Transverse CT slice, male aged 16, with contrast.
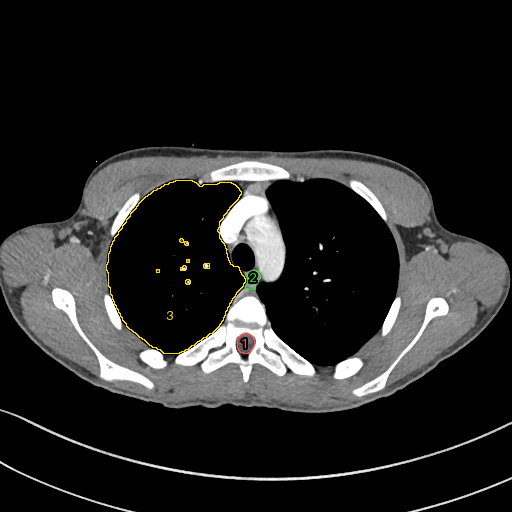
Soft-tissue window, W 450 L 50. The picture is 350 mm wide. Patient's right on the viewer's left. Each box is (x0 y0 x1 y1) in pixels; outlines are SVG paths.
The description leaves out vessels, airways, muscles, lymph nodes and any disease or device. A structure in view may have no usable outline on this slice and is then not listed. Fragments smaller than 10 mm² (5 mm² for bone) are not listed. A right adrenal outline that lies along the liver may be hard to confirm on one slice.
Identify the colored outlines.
1: spinal canal
2: esophagus
3: right lung
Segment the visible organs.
- Spinal canal: outline M244 333L250 334L254 339V345L250 352L248 353L240 352L237 348V339L241 334Z
- Right lung: outline M175 180H192L200 186L231 182L239 188L241 194L223 216L217 230L230 263L239 267L245 282L212 333L184 351L163 353L129 329L122 320L110 294L106 264L114 237L138 203L153 190Z; 81.4 cm²
- Left lung: outline M319 178L342 184L378 214L393 237L399 261L395 295L380 327L354 353L328 365L309 361L276 334L258 294L259 284L275 282L286 263V244L267 190L280 180L304 182Z; 88.3 cm²
- Thymus: outline M257 181L271 182L264 190L263 195L243 194L248 185Z; 1.3 cm²
- Esophagus: outline M253 270L258 271L260 278L255 285L254 289L245 288L247 283L246 274Z; 1.1 cm²
- Bones: outline M55 288L66 290L73 297L78 325L92 345L111 362L136 372L148 379L152 383V387L149 388L139 382L127 379H105L100 375V363L95 352L77 331L69 316L54 304L52 299V291Z; outline M107 295L111 299L119 317L121 326L119 328H117L112 323L106 310L104 298Z; outline M136 194L139 197L138 200L113 234L111 232V229L119 211L126 202Z; outline M149 349L155 350L161 354L162 359L165 362V365L163 367L154 368L146 363L140 357V354L142 352Z; outline M229 323L235 327L261 328L262 332L271 329L282 342L312 366L313 373L311 375L297 374L284 363L285 372L280 376L257 362L251 364L247 381L243 379L241 365L235 362H228L210 372H205L202 364L211 354L224 348L225 341L221 345L211 347L207 354L193 365L176 362L180 354Z with a hole M245 331L256 339L247 362L240 359L235 349L236 337Z; outline M245 161H255L277 166L285 170L288 173V176L264 180L212 179V172Z; outline M247 296L254 297L262 306L266 320L263 325H260L257 322H245L237 318L233 320H229L227 318L231 308L242 298Z; outline M351 358L359 359L362 364L360 368L355 373L346 378H336L334 375L336 372L337 365Z; outline M353 181L359 182L365 186L377 198L385 212V218L382 217L367 199L352 188L351 182Z; outline M435 297L443 298L445 300L448 305L447 313L440 316H435L427 323L421 335L415 343L398 360L392 368L382 388L362 395L355 394L353 392L354 390L374 380L385 372L409 345L422 326L428 302Z; outline M397 298H399L400 300V306L396 318L389 331L383 335L382 329L384 321L393 302Z
- Skin surface: outline M154 146L275 152L343 150L397 162L423 181L443 226L485 244L503 258L510 267V292L489 323L462 348L401 389L349 409L308 413L231 404L169 407L94 385L43 351L17 323L1 297L0 244L18 230L70 216L80 202L88 178L105 160L129 150Z